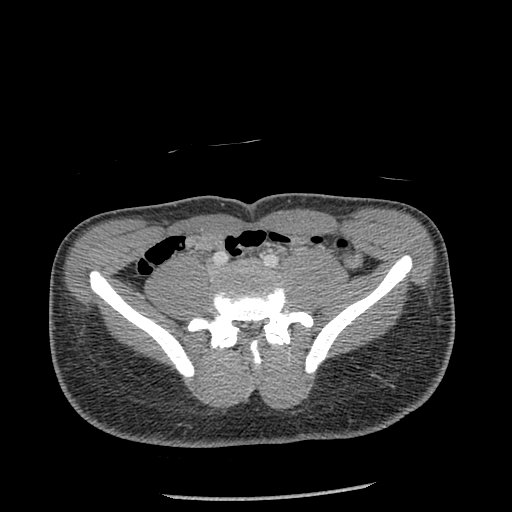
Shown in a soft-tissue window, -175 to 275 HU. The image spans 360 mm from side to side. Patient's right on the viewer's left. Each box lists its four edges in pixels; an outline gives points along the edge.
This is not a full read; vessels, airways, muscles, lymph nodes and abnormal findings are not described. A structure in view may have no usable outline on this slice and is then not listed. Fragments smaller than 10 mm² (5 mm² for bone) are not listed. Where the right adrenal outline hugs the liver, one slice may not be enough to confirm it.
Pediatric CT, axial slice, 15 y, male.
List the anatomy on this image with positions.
The small intestine is at outline (178, 234) (218, 235) (221, 237) (221, 249) (187, 249) (175, 254) (146, 276) (141, 275) (136, 271) (135, 262) (139, 256) (163, 238). Large intestine at outline (255, 227) (294, 235) (318, 235) (323, 238) (323, 241) (318, 245) (267, 242) (239, 258) (231, 258) (224, 249) (223, 237) (231, 232); outline (337, 237) (346, 238) (354, 244) (361, 253) (363, 258) (363, 263) (361, 265) (356, 267) (346, 267) (342, 263) (333, 247) (333, 242). Bones: outline (93, 272) (97, 272) (104, 278) (131, 308) (162, 327) (178, 342) (193, 367) (193, 373) (191, 375) (184, 375) (181, 373) (161, 346) (147, 332) (129, 321) (92, 289) (90, 275); outline (278, 289) (283, 291) (284, 302) (280, 310) (283, 314) (287, 316) (293, 312) (304, 312) (313, 321) (309, 327) (296, 321) (291, 322) (287, 326) (288, 343) (274, 344) (267, 340) (264, 331) (268, 322) (267, 318) (235, 319) (232, 324) (238, 329) (237, 339) (234, 344) (223, 348) (212, 346) (212, 335) (207, 328) (194, 331) (188, 328) (190, 322) (195, 318) (211, 323) (218, 317) (219, 312) (214, 303) (216, 298) (228, 298) (231, 302) (245, 298) (265, 300); left=251, top=342, right=259, bottom=361; outline (405, 256) (410, 258) (411, 267) (404, 277) (349, 323) (336, 336) (325, 357) (316, 368) (311, 372) (307, 371) (306, 357) (322, 329) (348, 306) (369, 295) (382, 282) (394, 264). Skin surface: outline (288, 192) (401, 202) (422, 212) (436, 226) (445, 244) (449, 263) (455, 332) (447, 367) (429, 398) (395, 423) (367, 435) (290, 443) (167, 447) (122, 439) (86, 421) (64, 395) (50, 351) (50, 276) (58, 248) (67, 234) (84, 220) (111, 210) (163, 204) (196, 196) (250, 202).